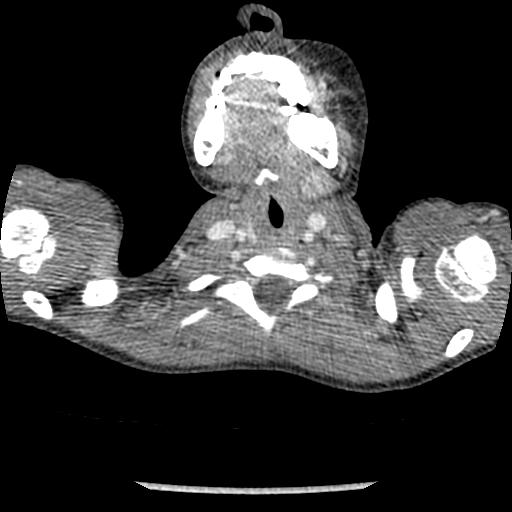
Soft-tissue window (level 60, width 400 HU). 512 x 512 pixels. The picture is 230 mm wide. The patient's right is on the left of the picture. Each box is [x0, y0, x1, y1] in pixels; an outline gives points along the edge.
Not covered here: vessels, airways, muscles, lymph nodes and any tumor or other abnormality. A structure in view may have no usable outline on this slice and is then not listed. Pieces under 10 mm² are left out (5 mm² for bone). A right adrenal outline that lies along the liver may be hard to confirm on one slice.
Axial CT image, girl, 6 years old, with intravenous and oral contrast.
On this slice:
Spinal canal: [253, 275, 290, 308]. Bones at outline 24,208 35,210 45,217 49,227 44,237 50,237 55,244 51,257 44,259 35,273 27,273 21,270 19,260 25,255 23,253 4,261 8,259 2,254 1,250 2,227 5,217 16,209 21,210; [23, 291, 52, 318]; [83, 279, 116, 306]; [182, 309, 206, 323]; [192, 276, 212, 289]; outline 253,53 289,61 303,81 307,102 305,105 298,101 290,103 288,98 279,91 281,82 267,76 264,77 262,70 252,73 247,71 231,73 229,75 230,83 224,84 219,91 223,101 223,109 219,115 223,132 221,144 216,150 213,161 204,166 195,158 193,140 197,126 208,107 207,101 215,94 213,89 220,81 222,71 233,65 239,57 246,58; outline 238,280 244,281 249,285 252,290 253,298 256,305 268,317 273,319 269,327 262,325 253,316 245,312 240,306 227,298 216,294 218,289 231,283 234,283; [244, 255, 308, 280]; [282, 107, 293, 113]; [289, 113, 337, 168]; [290, 283, 317, 305]; [375, 283, 396, 322]; [401, 257, 421, 298]; outline 474,235 484,240 490,247 495,261 495,277 486,283 488,292 482,296 482,300 462,301 438,281 439,279 435,276 436,263 442,254 443,248 446,250 446,256 455,260 455,247 463,240; [445, 329, 473, 356]. Skin surface: outline 248,1 257,1 289,33 329,43 342,50 355,65 368,110 358,198 365,217 372,225 386,224 407,205 425,198 487,202 510,214 511,282 507,300 510,304 495,341 480,356 420,385 379,393 337,389 273,371 156,373 113,361 51,333 22,324 4,308 0,282 1,206 12,180 23,168 35,167 83,180 104,191 121,214 120,255 127,269 144,271 170,250 202,198 187,163 181,138 181,112 186,90 200,62 236,30.